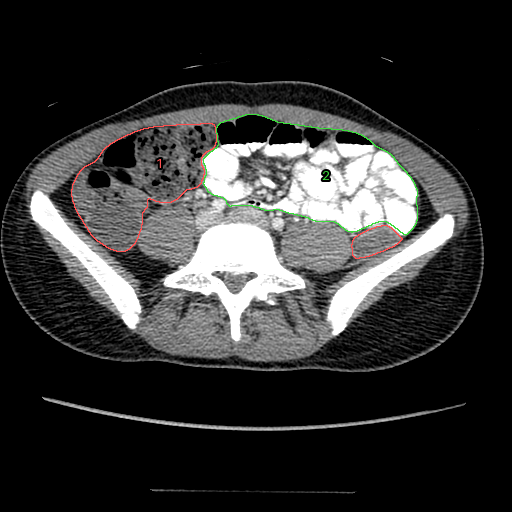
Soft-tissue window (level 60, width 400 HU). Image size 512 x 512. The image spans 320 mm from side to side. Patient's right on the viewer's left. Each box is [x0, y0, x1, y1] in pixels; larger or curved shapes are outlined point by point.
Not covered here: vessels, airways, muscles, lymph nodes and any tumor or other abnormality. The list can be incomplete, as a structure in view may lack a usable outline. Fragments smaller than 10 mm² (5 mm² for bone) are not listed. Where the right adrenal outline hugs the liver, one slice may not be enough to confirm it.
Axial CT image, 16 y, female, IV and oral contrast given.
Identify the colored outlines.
1: large intestine
2: small intestine
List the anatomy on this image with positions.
- Large intestine: outline 200,123 214,124 216,132 214,147 201,158 204,169 201,183 171,202 149,198 142,213 138,237 129,249 116,251 97,241 72,201 72,184 79,171 93,162 110,143 134,131 153,126; [351, 225, 402, 258]; 47.7 cm²
- Small intestine: outline 245,114 363,135 390,153 413,180 417,189 415,225 405,235 385,221 351,232 333,221 315,221 278,209 229,206 222,197 211,194 204,186 206,170 203,158 218,144 217,125; 69.7 cm²
- Bones: outline 37,191 48,198 66,225 131,286 140,306 135,327 131,328 127,325 104,289 78,258 33,219 30,204 32,196; outline 223,222 256,225 263,230 279,263 299,276 305,285 278,293 269,292 267,298 273,301 272,304 254,296 240,314 240,337 237,341 231,336 229,314 216,292 206,295 164,283 170,274 189,263 202,234 with a hole 216,270 234,273 251,271 257,276 248,281 239,293 233,294 211,274; outline 446,214 449,214 453,219 452,234 435,248 415,257 382,279 358,304 344,328 337,334 333,334 332,323 328,319 328,311 336,292 346,283 413,243
- Skin surface: outline 212,80 296,80 333,88 410,132 455,167 471,190 479,214 483,270 471,308 441,344 402,365 364,373 322,369 257,371 157,361 118,362 91,357 61,344 28,315 1,269 0,256 1,213 26,167 48,146 84,126 168,88